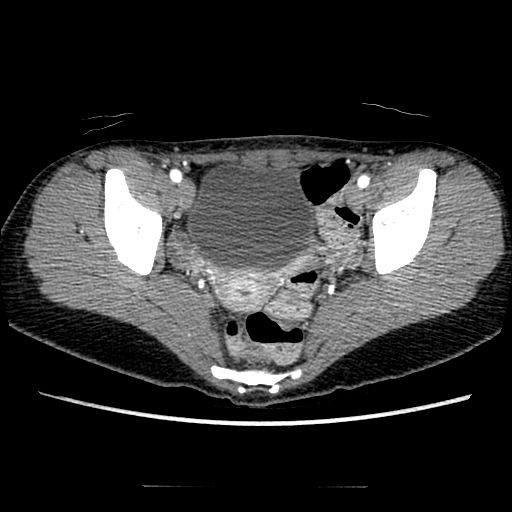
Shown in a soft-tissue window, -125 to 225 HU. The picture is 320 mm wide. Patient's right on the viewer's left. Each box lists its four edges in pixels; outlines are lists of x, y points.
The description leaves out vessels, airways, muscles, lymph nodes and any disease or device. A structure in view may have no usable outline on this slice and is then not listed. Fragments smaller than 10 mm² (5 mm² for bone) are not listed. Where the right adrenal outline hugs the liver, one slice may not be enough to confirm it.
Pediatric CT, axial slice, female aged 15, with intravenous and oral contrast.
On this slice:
| Organ or tissue | Where |
|---|---|
| Large intestine | outline (330, 161) (342, 161) (351, 168) (352, 176) (344, 188) (343, 197) (346, 207) (365, 220) (360, 236) (363, 256) (358, 265) (327, 276) (312, 294) (312, 315) (300, 323) (289, 325) (262, 308) (278, 290) (282, 270) (301, 257) (318, 234) (316, 209) (300, 182) (299, 172) (304, 167); 29.3 cm² |
| Urinary bladder | outline (223, 164) (295, 169) (299, 187) (313, 210) (315, 233) (300, 254) (281, 268) (274, 271) (243, 268) (222, 272) (205, 263) (195, 251) (190, 238) (189, 217) (203, 177) (210, 169); 43.7 cm² |
| Rectum | outline (245, 312) (264, 312) (286, 327) (302, 327) (303, 345) (297, 361) (292, 365) (282, 365) (266, 359) (250, 360) (232, 355) (228, 351) (224, 339) (224, 326) (230, 317); 12.9 cm² |
| Uterus and cervix | outline (175, 227) (185, 228) (187, 240) (194, 255) (210, 270) (221, 275) (230, 275) (241, 271) (276, 273) (278, 275) (277, 286) (257, 309) (233, 310) (226, 307) (219, 301) (203, 275) (197, 272) (182, 271) (168, 263) (166, 246) (170, 233); 13.1 cm² |
| Bones | outline (113, 168) (123, 173) (132, 197) (161, 218) (161, 234) (153, 264) (148, 273) (138, 273) (122, 263) (106, 233) (105, 182) (106, 174); outline (214, 366) (234, 370) (237, 372) (263, 372) (267, 374) (283, 374) (284, 376) (277, 382) (277, 390) (272, 392) (270, 390) (271, 387) (268, 384) (248, 384) (229, 378) (218, 378) (212, 372) (212, 368); left=292, top=370, right=300, bottom=377; outline (424, 169) (435, 173) (435, 192) (427, 236) (410, 262) (388, 273) (380, 273) (376, 269) (373, 218) (382, 208) (407, 197) (413, 191) (418, 176) |
| Skin surface | outline (271, 134) (349, 140) (422, 140) (455, 148) (488, 166) (499, 180) (510, 214) (510, 297) (496, 334) (482, 345) (438, 367) (359, 389) (264, 410) (246, 410) (190, 389) (161, 387) (94, 365) (14, 328) (1, 297) (1, 223) (26, 187) (47, 166) (76, 150) (105, 140) (180, 141) |